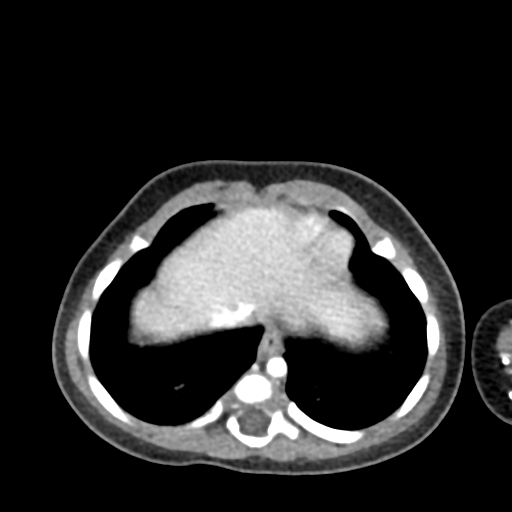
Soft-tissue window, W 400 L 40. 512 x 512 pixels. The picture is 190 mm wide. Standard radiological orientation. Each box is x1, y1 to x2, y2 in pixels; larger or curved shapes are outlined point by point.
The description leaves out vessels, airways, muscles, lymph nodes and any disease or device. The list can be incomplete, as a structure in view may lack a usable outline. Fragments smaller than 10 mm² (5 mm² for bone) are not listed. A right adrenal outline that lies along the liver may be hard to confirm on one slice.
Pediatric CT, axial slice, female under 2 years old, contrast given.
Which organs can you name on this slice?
Right lung, liver, vertebral canal, esophagus, heart and left lung.
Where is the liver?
Outline [255, 204, 287, 212, 289, 215, 283, 229, 286, 246, 316, 270, 348, 282, 374, 305, 380, 326, 369, 343, 355, 345, 320, 330, 295, 334, 266, 322, 213, 329, 175, 339, 146, 339, 138, 332, 134, 325, 136, 308, 155, 288, 168, 266, 213, 225].
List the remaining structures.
Right lung: outline [202, 205, 211, 206, 210, 215, 172, 247, 160, 259, 149, 280, 132, 293, 126, 310, 123, 340, 128, 346, 140, 350, 162, 349, 225, 332, 258, 329, 260, 335, 255, 358, 199, 415, 181, 423, 153, 423, 121, 406, 96, 374, 90, 356, 92, 318, 102, 294, 122, 267, 135, 254, 149, 247, 173, 216, 187, 208]
Vertebral canal: x1=239 y1=407 x2=269 y2=435
Esophagus: x1=257 y1=328 x2=285 y2=361
Heart: outline [305, 208, 313, 208, 323, 213, 352, 237, 354, 244, 342, 275, 332, 275, 312, 266, 288, 246, 285, 235, 288, 221, 294, 213]
Left lung: outline [338, 214, 347, 217, 369, 250, 387, 262, 403, 279, 425, 321, 425, 359, 413, 386, 384, 417, 353, 429, 333, 427, 311, 417, 286, 390, 289, 373, 286, 355, 291, 344, 301, 348, 308, 345, 336, 360, 368, 369, 377, 366, 390, 370, 402, 353, 403, 344, 391, 310, 358, 278, 354, 264, 358, 239, 347, 225, 336, 218]
Bone: x1=77 y1=311 x2=90 y2=357; outline [91, 376, 103, 387, 127, 418, 127, 421, 124, 421, 116, 417, 106, 409, 98, 400, 92, 391, 89, 383, 89, 378]; x1=93 y1=260 x2=120 y2=298; x1=130 y1=236 x2=147 y2=250; x1=192 y1=402 x2=221 y2=426; outline [277, 411, 281, 413, 283, 419, 287, 423, 297, 430, 296, 437, 291, 438, 283, 432, 278, 432, 273, 435, 271, 439, 264, 445, 259, 447, 250, 446, 238, 439, 227, 426, 228, 420, 231, 417, 233, 417, 237, 422, 238, 431, 241, 434, 254, 437, 265, 437, 268, 435, 268, 428, 271, 423, 272, 415]; x1=235 y1=374 x2=271 y2=402; outline [292, 402, 301, 412, 319, 424, 336, 430, 359, 432, 361, 435, 356, 440, 348, 443, 335, 442, 320, 437, 306, 429, 289, 414, 288, 406]; x1=373 y1=238 x2=395 y2=258; outline [424, 376, 427, 376, 428, 380, 420, 397, 407, 412, 403, 415, 398, 416, 397, 414, 406, 399, 417, 383]; x1=403 y1=268 x2=427 y2=302; x1=427 y1=315 x2=439 y2=354
Body surface (skin): outline [200, 160, 305, 160, 348, 168, 390, 192, 419, 223, 445, 261, 461, 295, 465, 338, 462, 375, 452, 405, 424, 439, 400, 455, 361, 469, 326, 475, 267, 475, 204, 465, 166, 465, 140, 459, 107, 443, 76, 414, 58, 384, 52, 361, 54, 324, 66, 285, 88, 247, 149, 180, 175, 166]; x1=471 y1=299 x2=510 y2=421